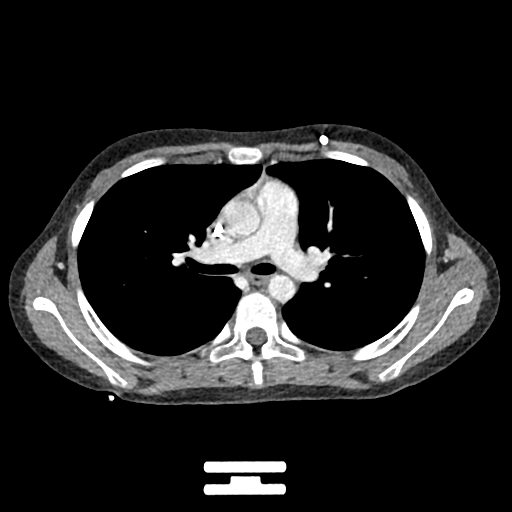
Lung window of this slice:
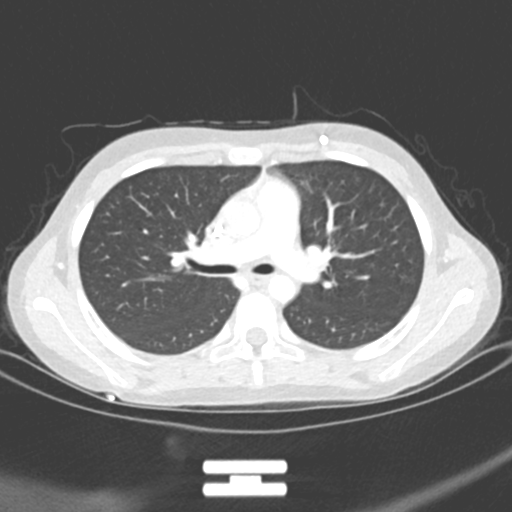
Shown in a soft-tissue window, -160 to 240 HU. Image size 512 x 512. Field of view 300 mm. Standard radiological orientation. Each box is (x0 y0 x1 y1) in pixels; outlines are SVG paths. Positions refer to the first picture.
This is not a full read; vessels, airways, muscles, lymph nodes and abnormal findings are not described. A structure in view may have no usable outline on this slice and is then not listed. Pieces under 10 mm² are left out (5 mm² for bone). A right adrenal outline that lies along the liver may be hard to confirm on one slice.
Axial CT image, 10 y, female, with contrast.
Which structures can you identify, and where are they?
[{"structure": "spinal canal", "location": ["(247 328 266 344)"]},
{"structure": "right lung", "location": ["outline M172 164H256L261 170L254 182L221 207L206 227L200 244L190 233L186 241L188 249L171 254V264L176 267L187 259L206 265L234 266L236 270L226 275L241 293L233 312L220 331L201 345L177 355H156L129 346L100 319L82 288L78 246L94 207L113 185L148 168Z"]},
{"structure": "left lung", "location": ["outline M309 160H340L380 174L406 202L423 247V274L417 295L407 312L380 337L350 349H329L299 337L282 314V309L303 284L320 279L332 257L359 258L364 255L338 253L329 245L322 248L308 245L304 248L300 244L298 192L288 180L269 169L282 162Z with a hole M328 200L335 206L334 228L329 233L325 230Z"]},
{"structure": "heart", "location": ["outline M264 177L281 182L295 195L299 250L297 264L283 268L269 255L238 263L218 261L209 249L208 231L211 224L231 199Z"]},
{"structure": "esophagus", "location": ["(248 275 269 285)"]},
{"structure": "bones", "location": ["outline M37 297H44L50 300L56 307L66 327L73 336L87 350L114 371L126 383L123 385L116 377L113 378L115 381V383H113L101 366L74 343L62 327L59 320L51 312L46 310L35 309L33 306V301Z", "outline M90 202L93 203L91 213L79 240L74 245L71 237L74 223L80 212Z", "outline M79 291L81 292L96 316L107 330L132 355L144 363L123 358L102 343L88 325L80 309L78 303Z", "(122 160 161 176)", "outline M255 293L266 297L273 306L278 337L287 344L299 349L303 353V359L296 360L281 356L264 358L262 356V346L267 342L268 337L266 331L257 325L250 327L245 333V340L251 346V357L247 359L231 357L219 361L210 359L213 350L221 344L229 343L234 338L238 306L244 297Z", "(214 325 229 343)", "(228 148 261 163)", "(252 361 262 384)", "(281 323 297 342)", "(328 152 366 165)", "outline M416 306L418 307V312L414 322L406 334L395 345L386 352L375 357H371L368 359H355V356L361 349L389 333Z", "outline M464 288L473 291V297L471 300L467 303H463L454 307L447 315L437 331L403 363L399 372L396 375L393 374L395 371L394 368L390 370L382 379L379 375L411 351L437 325L453 297L458 291Z", "outline M409 198L416 202L427 220L431 234V249L429 252L427 251L424 245L420 231L410 208Z"]},
{"structure": "skin surface", "location": ["outline M308 124L357 126L396 144L423 171L455 221L493 259L499 277V304L495 316L479 340L450 365L415 384L374 399L149 405L119 399L67 379L47 365L22 338L8 304V284L14 265L44 228L78 175L105 148L132 134L162 128L242 132L276 131Z"]}]